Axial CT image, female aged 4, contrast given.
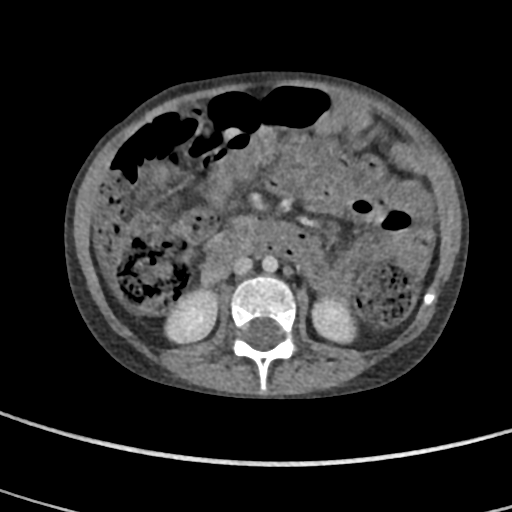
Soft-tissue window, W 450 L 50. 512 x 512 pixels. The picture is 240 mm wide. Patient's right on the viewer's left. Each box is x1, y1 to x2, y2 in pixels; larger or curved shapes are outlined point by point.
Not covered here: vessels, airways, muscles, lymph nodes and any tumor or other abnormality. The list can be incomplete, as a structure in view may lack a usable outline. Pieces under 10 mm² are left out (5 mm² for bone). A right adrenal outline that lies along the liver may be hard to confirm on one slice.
Outlined structures:
Large intestine at outline [278, 84, 322, 88, 367, 108, 410, 148, 424, 172, 419, 174, 399, 168, 383, 153, 376, 137, 368, 145, 355, 149, 338, 134, 317, 136, 309, 130, 264, 126, 253, 134, 249, 147, 231, 152, 201, 188, 204, 198, 217, 212, 220, 223, 203, 243, 188, 288, 165, 315, 143, 316, 127, 311, 117, 301, 102, 275, 91, 234, 96, 190, 111, 156, 131, 132, 165, 110, 228, 90, 261, 96]; outline [382, 261, 399, 262, 412, 273, 418, 283, 417, 299, 409, 315, 395, 326, 385, 330, 374, 329, 362, 323, 356, 316, 350, 299, 352, 287, 359, 274, 368, 266]. Right kidney: outline [200, 288, 209, 288, 215, 293, 217, 315, 213, 327, 206, 336, 197, 341, 189, 343, 176, 343, 171, 341, 164, 332, 168, 317, 177, 303, 185, 295]. Small intestine at outline [266, 129, 305, 132, 312, 138, 336, 136, 341, 144, 352, 150, 355, 160, 358, 161, 363, 153, 370, 153, 383, 160, 394, 177, 419, 179, 434, 200, 436, 216, 435, 240, 423, 281, 420, 283, 413, 271, 401, 261, 380, 259, 358, 272, 349, 289, 347, 302, 333, 293, 316, 296, 310, 279, 297, 263, 265, 253, 259, 259, 239, 257, 228, 274, 210, 285, 202, 285, 204, 246, 224, 229, 226, 219, 236, 214, 276, 218, 309, 230, 320, 239, 330, 267, 362, 232, 353, 221, 330, 213, 310, 211, 292, 197, 273, 195, 258, 183, 245, 189, 238, 209, 226, 215, 220, 213, 203, 192, 207, 181, 233, 153, 249, 150, 255, 136]. The spinal canal is at outline [257, 317, 267, 317, 274, 320, 281, 330, 280, 341, 275, 346, 269, 349, 261, 350, 253, 347, 249, 344, 244, 336, 244, 332, 248, 323, 252, 319]. Left kidney: outline [322, 296, 332, 296, 341, 300, 351, 311, 355, 320, 355, 336, 349, 343, 338, 343, 331, 339, 322, 337, 317, 332, 312, 321, 311, 311, 313, 303]. Skeleton: outline [257, 278, 274, 279, 286, 286, 290, 292, 295, 312, 291, 328, 288, 332, 269, 315, 257, 315, 240, 326, 236, 325, 232, 315, 234, 295, 238, 287, 244, 282]; outline [289, 336, 291, 343, 293, 345, 293, 349, 290, 356, 287, 358, 274, 358, 269, 362, 265, 376, 265, 388, 262, 389, 260, 371, 257, 363, 252, 358, 246, 355, 236, 354, 234, 350, 234, 345, 236, 341, 240, 340, 255, 350, 265, 352, 273, 349, 277, 345, 285, 341]. The outer skin contour is at outline [256, 71, 325, 74, 373, 88, 417, 117, 440, 141, 456, 168, 465, 197, 469, 227, 461, 287, 451, 314, 433, 346, 411, 369, 388, 383, 365, 391, 308, 399, 249, 399, 181, 389, 150, 380, 119, 363, 94, 337, 76, 305, 66, 268, 65, 211, 72, 184, 96, 144, 143, 103, 172, 86].